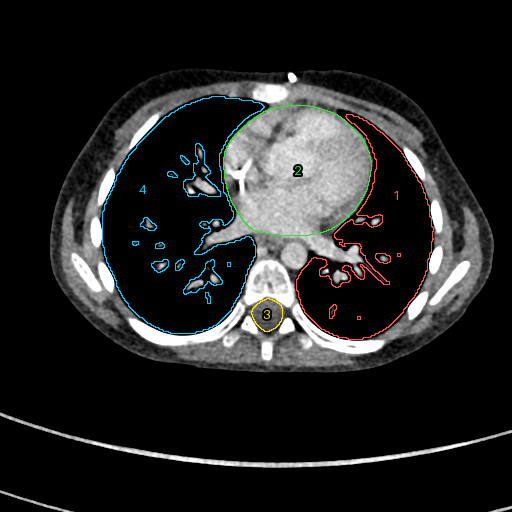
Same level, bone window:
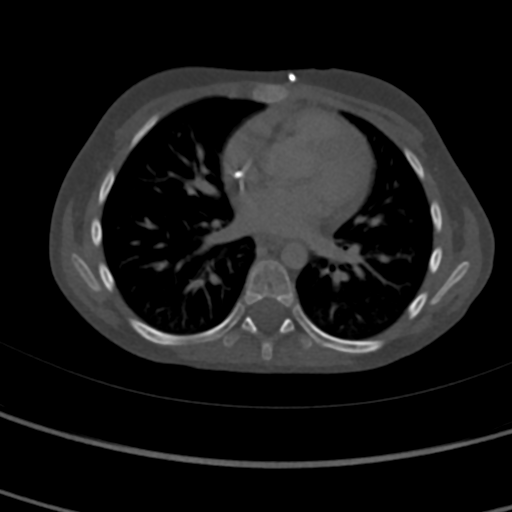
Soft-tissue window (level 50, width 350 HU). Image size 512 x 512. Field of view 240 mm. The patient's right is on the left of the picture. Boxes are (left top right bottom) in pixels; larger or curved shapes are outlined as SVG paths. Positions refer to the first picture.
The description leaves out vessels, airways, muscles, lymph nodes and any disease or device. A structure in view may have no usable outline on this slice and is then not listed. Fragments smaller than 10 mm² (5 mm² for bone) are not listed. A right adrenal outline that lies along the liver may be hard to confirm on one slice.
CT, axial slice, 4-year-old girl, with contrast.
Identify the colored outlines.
1: left lung
2: heart
3: spinal canal
4: right lung
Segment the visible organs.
The right lung is at outline M211 96L252 100L264 107L232 132L219 154L223 191L233 217L225 225L220 219L209 223L202 221L199 224L204 228L209 226L210 231L203 236L194 253L201 254L217 244L249 236L255 245V256L239 296L216 325L195 333H170L139 317L118 290L104 255L102 211L116 175L136 145L171 112Z with a hole M197 143L204 151V164L210 171L205 177L220 192L219 196L201 193L189 196L183 187V182L195 175L193 164L198 162L195 154Z with a hole M145 217L156 226L153 230L140 225Z with a hole M164 259L168 265L158 272L151 264Z with a hole M212 259V269L222 282L214 285L208 281L195 292L185 294L183 290L189 281L198 277Z. The heart is at outline M288 105L314 106L337 114L360 135L369 152L371 170L362 199L342 222L320 233L279 235L255 231L242 220L226 188L223 157L232 137L263 111Z. The spinal canal is at outline M266 298L276 301L282 307L281 321L275 328L269 331H264L261 329L255 323L251 314L252 308L257 303Z. Esophagus at (257 235 277 248). Left lung: outline M346 114L372 124L401 151L421 183L433 227L427 270L414 297L388 327L362 339L338 337L321 329L304 312L296 290L298 275L313 257L326 260L327 264L319 274L328 275L336 287L350 279L342 270L344 265L350 266L362 279V264L384 284L389 283L366 261L358 243L342 246L339 244L342 240L334 237V233L350 219L355 224L366 222L372 227L382 221L379 214L372 217L356 214L372 188L376 160L366 136L346 118Z with a hole M377 253L388 255L390 260L380 262L375 257Z. Skeleton: (72 254 100 291); (90 218 101 246); (98 170 114 204); (98 263 113 291); outline M155 115H157V119L155 122L130 147L134 135L152 116Z; outline M239 302L243 306V313L226 332L227 334L230 332H237L239 334V337L232 345H229L225 341L223 342L221 337L197 342L189 340L186 343L178 345L159 344L146 339L136 331L130 323V319H135L165 334L174 336H193L206 332L219 325L232 313Z; (242 316 257 333); outline M269 260L277 262L281 266L285 277L291 285L293 301L290 305L287 306L269 295H266L261 299L249 304L246 303L244 299L250 274L253 268L259 262Z; outline M260 84L279 86L283 88L287 93L283 98L278 101L270 102L262 100L254 96V92L258 85Z; (262 342 271 359); outline M296 304L299 306L304 316L312 324L330 336L350 341L380 340L382 341V344L373 351L363 353L342 352L325 347L315 341H313L308 348H304L294 341H291L287 332L281 333L279 330L284 320L288 318L297 332L301 334H305L307 332L293 312V308Z; (404 148 424 178); (408 292 427 319); (429 247 442 273); outline M463 261H467L469 263L466 272L446 291L436 303L431 304L430 301L432 298L445 283L456 267Z; (431 201 442 231). Outer skin contour: outline M189 67L242 71H351L381 80L415 102L435 128L473 192L491 230L493 255L489 274L463 314L435 339L403 357L368 369L330 373L243 372L157 361L123 348L96 329L66 297L52 270L50 230L58 194L85 143L106 112L125 92L161 72Z.